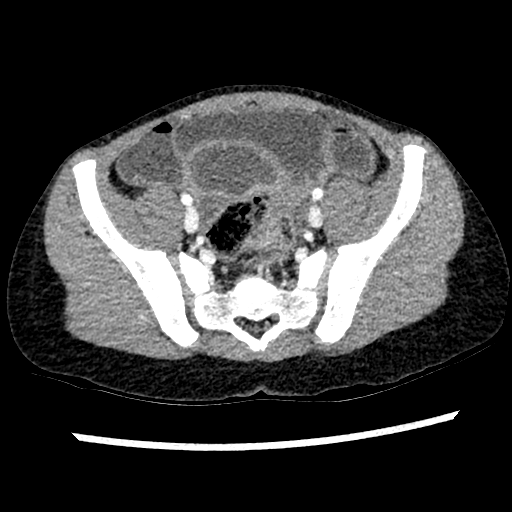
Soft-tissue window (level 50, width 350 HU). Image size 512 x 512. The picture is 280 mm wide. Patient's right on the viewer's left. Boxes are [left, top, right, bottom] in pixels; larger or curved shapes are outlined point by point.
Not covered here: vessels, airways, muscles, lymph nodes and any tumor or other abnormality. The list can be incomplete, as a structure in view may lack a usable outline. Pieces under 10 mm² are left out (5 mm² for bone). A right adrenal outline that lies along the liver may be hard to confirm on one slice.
Axial CT image, 9-year-old girl, contrast-enhanced.
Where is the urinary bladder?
Outline 245,104 256,104 266,109 284,105 315,106 329,109 339,116 327,130 329,170 320,185 308,189 298,187 270,149 248,139 222,137 206,140 180,157 173,139 174,127 180,119 190,114.
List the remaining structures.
- Small intestine: outline 163,119 175,123 171,129 171,140 180,160 200,145 214,140 244,140 267,149 279,161 289,182 308,193 303,222 300,225 289,206 268,189 256,188 241,197 228,198 201,223 191,193 172,188 139,187 123,181 116,170 119,156; [328, 120, 378, 178]
- Large intestine: outline 255,190 266,191 284,203 297,227 296,241 290,247 271,242 245,251 231,260 222,259 208,244 204,226 226,202 244,198
- Bones: outline 85,160 93,160 95,163 99,199 116,230 138,249 162,251 171,264 181,286 187,322 197,334 191,344 177,343 162,329 130,271 93,230 82,209 73,171 77,164; outline 320,250 325,253 325,264 313,289 317,299 315,312 307,324 284,329 258,350 252,349 229,331 205,327 198,321 194,314 195,294 185,280 179,261 179,255 183,253 206,266 219,295 231,292 238,283 248,278 260,278 279,290 291,292 298,285 302,260 with a hole 274,312 279,315 279,321 259,339 233,321 238,315 260,319; outline 411,144 424,150 419,201 408,221 372,268 349,326 337,340 324,341 316,329 326,308 328,277 338,249 370,239 385,223 400,190 404,172 404,148
- Skin surface: outline 242,84 294,86 328,94 413,128 439,147 481,203 510,262 509,296 499,327 487,341 444,363 385,385 351,387 306,397 254,395 219,401 162,401 121,393 45,371 23,354 14,338 6,307 10,265 31,211 62,162 91,140 175,100 212,88